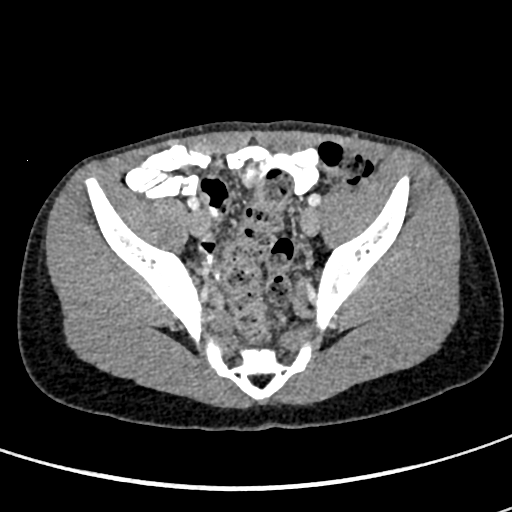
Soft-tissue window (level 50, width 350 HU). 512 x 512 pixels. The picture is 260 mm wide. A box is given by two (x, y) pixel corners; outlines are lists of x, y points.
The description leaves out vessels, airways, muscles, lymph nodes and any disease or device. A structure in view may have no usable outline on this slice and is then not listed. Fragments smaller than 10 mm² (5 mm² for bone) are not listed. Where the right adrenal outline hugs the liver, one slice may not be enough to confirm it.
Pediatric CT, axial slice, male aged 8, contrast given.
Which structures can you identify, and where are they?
The small bowel is at outline (174, 145) (209, 156) (220, 156) (247, 145) (257, 145) (275, 153) (313, 147) (317, 153) (315, 168) (319, 176) (305, 194) (297, 194) (294, 191) (295, 178) (276, 165) (264, 173) (250, 190) (233, 172) (220, 171) (219, 176) (227, 185) (231, 201) (217, 234) (210, 266) (198, 248) (198, 242) (212, 224) (200, 199) (195, 195) (150, 199) (132, 191) (125, 180) (126, 173) (145, 158). The large bowel is at outline (274, 167) (293, 179) (284, 214) (285, 230) (295, 245) (290, 273) (292, 294) (284, 310) (272, 310) (279, 323) (276, 338) (271, 343) (259, 345) (245, 340) (238, 333) (222, 288) (214, 278) (214, 259) (222, 241) (240, 225) (242, 212) (251, 202) (258, 184); (317, 140)-(374, 190). Bone at outline (89, 178) (95, 179) (114, 211) (134, 234) (151, 246) (172, 253) (182, 263) (195, 288) (201, 308) (197, 340) (183, 322) (155, 296) (157, 294) (147, 281) (107, 242) (88, 193) (86, 180); outline (210, 342) (217, 346) (220, 351) (221, 360) (229, 370) (243, 364) (242, 352) (244, 350) (269, 350) (274, 353) (275, 361) (285, 367) (289, 367) (295, 361) (300, 350) (305, 346) (310, 348) (310, 357) (305, 367) (301, 371) (292, 374) (277, 390) (266, 397) (256, 399) (241, 389) (230, 378) (219, 375) (212, 367) (207, 354) with a hole (256, 372) (274, 372) (276, 375) (260, 390) (253, 386) (246, 377) (249, 373); outline (404, 176) (408, 179) (408, 196) (404, 217) (395, 239) (322, 329) (317, 321) (316, 301) (328, 259) (338, 246) (357, 237) (372, 224) (396, 184). Body surface (skin) at outline (277, 120) (331, 124) (403, 140) (427, 152) (454, 178) (481, 223) (501, 288) (503, 332) (489, 367) (461, 387) (381, 417) (328, 427) (253, 432) (160, 429) (127, 423) (67, 407) (39, 389) (27, 373) (19, 350) (18, 288) (24, 251) (34, 220) (63, 176) (92, 155) (166, 132) (212, 122).